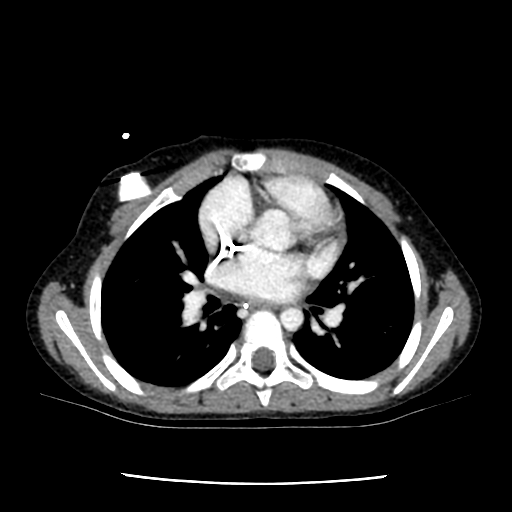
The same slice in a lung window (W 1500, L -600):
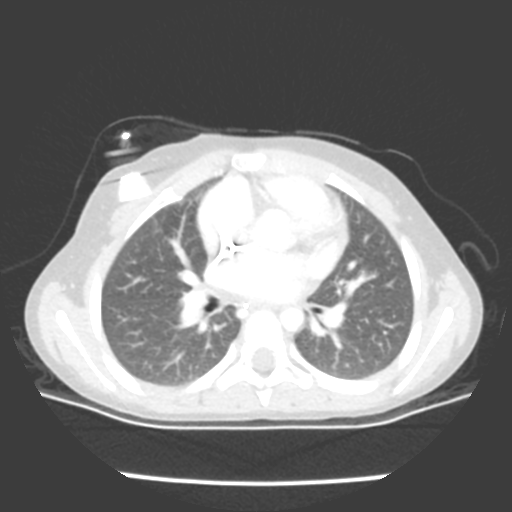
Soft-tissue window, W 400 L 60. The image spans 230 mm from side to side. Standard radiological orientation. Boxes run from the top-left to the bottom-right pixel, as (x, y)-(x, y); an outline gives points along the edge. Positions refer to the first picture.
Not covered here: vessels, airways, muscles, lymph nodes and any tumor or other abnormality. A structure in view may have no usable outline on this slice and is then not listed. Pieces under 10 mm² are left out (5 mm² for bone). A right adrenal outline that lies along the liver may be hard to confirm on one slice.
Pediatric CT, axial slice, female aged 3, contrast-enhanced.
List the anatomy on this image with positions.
[{"structure": "vertebral canal", "location": ["(253, 349)-(271, 370)"]},
{"structure": "right lung", "location": ["outline (197, 189) (195, 224) (207, 260) (202, 269) (194, 270) (180, 244) (180, 233) (169, 240) (183, 265) (177, 276) (189, 287) (179, 298) (176, 327) (194, 330) (198, 334) (217, 332) (225, 324) (215, 323) (212, 319) (230, 306) (239, 321) (239, 330) (223, 356) (204, 373) (190, 375) (179, 383) (156, 383) (132, 374) (112, 350) (102, 324) (102, 289) (116, 257) (132, 235) (157, 212) (181, 203)"], "area": "area 29.4 cm²"},
{"structure": "left lung", "location": ["outline (304, 329) (308, 330) (311, 335) (315, 337) (315, 340) (317, 342) (321, 338) (330, 338) (335, 347) (335, 355) (333, 357) (335, 361) (331, 365) (330, 370) (327, 371) (311, 363) (298, 348) (295, 338)", "outline (346, 198) (371, 213) (397, 245) (407, 269) (413, 302) (411, 324) (399, 352) (384, 367) (360, 377) (349, 377) (337, 371) (338, 354) (344, 347) (338, 330) (346, 318) (348, 299) (377, 274) (361, 269) (351, 278) (336, 276) (333, 285) (340, 298) (336, 303) (323, 305) (312, 299) (338, 265) (350, 241)"], "area": "area 21.3 cm²"},
{"structure": "heart", "location": ["outline (236, 174) (306, 176) (322, 185) (336, 202) (343, 218) (345, 242) (330, 270) (303, 303) (278, 305) (237, 295) (205, 278) (203, 272) (209, 255) (200, 228) (199, 210) (206, 196) (221, 180)"], "area": "area 31.5 cm²"},
{"structure": "esophagus", "location": ["(241, 300)-(260, 310)"]},
{"structure": "bone", "location": ["outline (59, 310) (62, 310) (67, 316) (73, 330) (93, 364) (102, 375) (115, 386) (113, 390) (109, 389) (103, 384) (88, 365) (79, 350) (58, 325) (55, 315) (56, 312)", "(89, 276)-(100, 339)", "outline (105, 354) (109, 356) (134, 379) (142, 393) (137, 394) (126, 389) (110, 373) (103, 359) (103, 356)", "outline (170, 187) (172, 191) (180, 198) (161, 206) (147, 217) (128, 236) (126, 236) (129, 228) (140, 214) (165, 189)", "outline (232, 345) (234, 346) (236, 351) (234, 358) (211, 384) (207, 387) (196, 391) (188, 391) (187, 389) (193, 383) (204, 376) (225, 357)", "outline (261, 311) (279, 322) (281, 339) (285, 346) (287, 358) (296, 368) (311, 376) (312, 382) (309, 387) (303, 388) (286, 380) (270, 386) (265, 383) (258, 386) (240, 380) (224, 389) (218, 387) (217, 381) (241, 357) (241, 349) (246, 342) (248, 321) (253, 314) with a hole (261, 346) (271, 349) (276, 357) (275, 369) (265, 378) (261, 377) (251, 367) (252, 354)", "(232, 154)-(265, 171)", "(257, 389)-(271, 405)", "outline (292, 345) (304, 361) (324, 374) (343, 380) (374, 381) (377, 383) (377, 385) (371, 391) (362, 394) (348, 394) (332, 391) (325, 388) (319, 385) (316, 377) (291, 355) (290, 346)", "outline (331, 173) (333, 173) (355, 190) (363, 201) (362, 202) (358, 200) (339, 187) (331, 183) (328, 183) (326, 180)", "outline (447, 307) (450, 307) (453, 312) (453, 317) (450, 324) (428, 352) (425, 359) (411, 379) (399, 392) (394, 393) (395, 388) (412, 370) (425, 351) (427, 345) (434, 334) (441, 315)", "(399, 322)-(421, 367)", "outline (402, 240) (404, 240) (410, 247) (418, 264) (420, 274) (420, 292) (419, 296) (417, 297) (412, 285) (408, 266) (402, 250)"]},
{"structure": "body surface (skin)", "location": ["outline (210, 135) (317, 140) (363, 156) (391, 174) (435, 225) (476, 288) (480, 303) (479, 328) (459, 365) (426, 393) (393, 409) (367, 416) (323, 420) (218, 422) (149, 419) (101, 405) (65, 383) (41, 357) (30, 337) (27, 306) (36, 282) (71, 238) (92, 194) (108, 174) (159, 148)"]}]